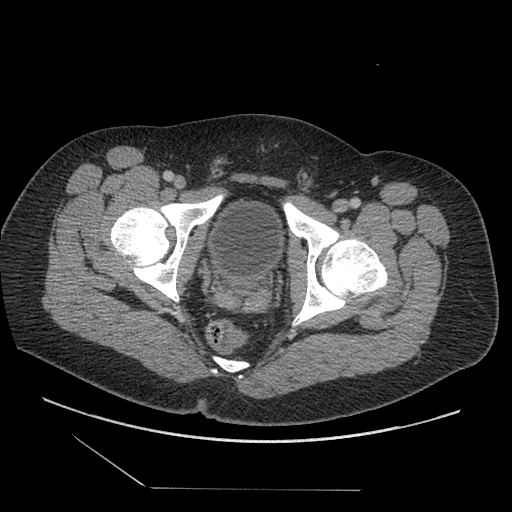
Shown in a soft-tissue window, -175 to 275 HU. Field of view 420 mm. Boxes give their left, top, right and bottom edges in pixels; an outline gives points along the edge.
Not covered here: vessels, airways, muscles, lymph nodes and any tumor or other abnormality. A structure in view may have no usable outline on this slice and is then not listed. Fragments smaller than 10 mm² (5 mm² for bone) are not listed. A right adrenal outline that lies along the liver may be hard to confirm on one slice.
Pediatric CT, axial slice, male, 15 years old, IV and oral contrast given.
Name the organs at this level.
Bladder, rectum, head of the right femur and head of the left femur.
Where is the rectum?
At left=204, top=319, right=247, bottom=355.
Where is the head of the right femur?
Outline (138, 207) (155, 210) (167, 223) (166, 236) (168, 245) (165, 252) (154, 262) (145, 265) (136, 265) (125, 259) (116, 250) (111, 240) (113, 227) (120, 216) (127, 210).
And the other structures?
- Bladder: outline (244, 200) (262, 202) (272, 208) (281, 222) (284, 239) (283, 251) (277, 264) (266, 275) (250, 282) (227, 279) (213, 264) (207, 245) (210, 232) (220, 214) (234, 202)
- Head of the left femur: outline (346, 239) (359, 241) (375, 253) (386, 274) (386, 284) (383, 287) (354, 297) (340, 297) (329, 290) (322, 278) (324, 259) (334, 244)
- Remaining bones: outline (219, 195) (222, 197) (214, 212) (203, 223) (195, 224) (187, 234) (185, 247) (176, 272) (175, 287) (178, 299) (176, 301) (168, 297) (151, 284) (141, 280) (134, 273) (133, 269) (135, 267) (139, 266) (141, 268) (156, 261) (165, 264) (176, 246) (176, 229) (161, 211) (161, 207) (172, 203) (204, 202); left=213, top=370, right=216, bottom=372; outline (215, 356) (228, 361) (231, 360) (237, 362) (246, 362) (248, 365) (235, 371) (228, 371) (214, 359); outline (288, 202) (302, 213) (326, 225) (338, 234) (337, 239) (324, 247) (317, 256) (314, 270) (317, 282) (345, 302) (340, 308) (321, 312) (297, 324) (293, 323) (302, 308) (307, 290) (309, 247) (308, 241) (303, 236) (297, 236) (290, 229) (284, 209) (284, 205)
- Body surface (skin): outline (235, 114) (295, 118) (329, 132) (361, 152) (401, 152) (427, 160) (452, 174) (468, 190) (479, 209) (493, 261) (499, 313) (495, 336) (485, 355) (473, 365) (430, 387) (378, 409) (321, 423) (262, 428) (222, 423) (195, 413) (181, 415) (145, 407) (108, 393) (23, 351) (14, 338) (1, 290) (1, 227) (41, 165) (71, 140) (96, 130) (133, 125) (173, 126)